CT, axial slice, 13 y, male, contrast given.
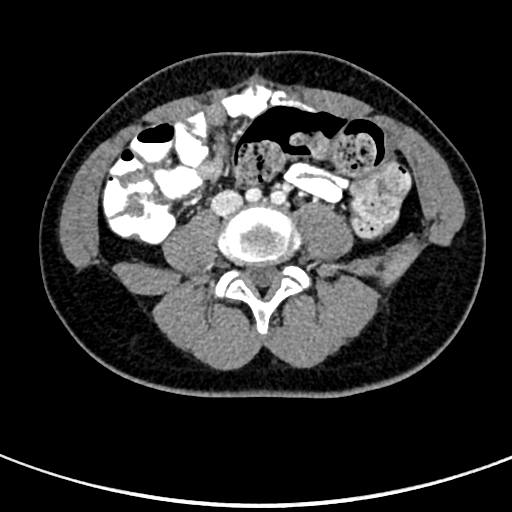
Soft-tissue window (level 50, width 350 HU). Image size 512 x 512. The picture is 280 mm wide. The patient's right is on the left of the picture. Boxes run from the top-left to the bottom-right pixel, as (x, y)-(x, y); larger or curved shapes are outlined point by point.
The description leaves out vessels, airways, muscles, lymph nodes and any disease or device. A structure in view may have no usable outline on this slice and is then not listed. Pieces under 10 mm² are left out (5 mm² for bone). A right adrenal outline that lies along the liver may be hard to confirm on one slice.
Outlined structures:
[{"structure": "large bowel", "location": ["outline (160, 121) (174, 125) (173, 144) (166, 155) (149, 167) (160, 192) (173, 205) (176, 224) (165, 241) (157, 245) (120, 237) (104, 215) (102, 192) (110, 167) (124, 146) (139, 130)", "outline (275, 105) (309, 112) (324, 110) (343, 116) (368, 117) (384, 129) (392, 156) (411, 174) (411, 186) (401, 203) (397, 221) (385, 235) (376, 241) (357, 236) (347, 212) (348, 189) (352, 180) (337, 173) (335, 165) (328, 161) (289, 158) (266, 186) (236, 185) (231, 166) (234, 142) (254, 117)"]},
{"structure": "small bowel", "location": ["outline (254, 84) (286, 92) (315, 109) (311, 111) (281, 103) (265, 107) (243, 121) (232, 134) (225, 171) (219, 179) (206, 183) (180, 201) (168, 197) (160, 187) (153, 166) (171, 151) (177, 133) (176, 123)", "outline (296, 162) (304, 162) (319, 166) (347, 179) (348, 183) (341, 199) (336, 202) (330, 202) (286, 181) (283, 178) (284, 173) (292, 164)"]},
{"structure": "bone", "location": ["outline (289, 266) (302, 270) (309, 281) (305, 287) (286, 296) (279, 302) (270, 314) (267, 321) (267, 329) (263, 333) (258, 330) (256, 317) (251, 307) (245, 301) (224, 294) (218, 295) (216, 292) (216, 287) (220, 279) (226, 273) (234, 272) (236, 274) (235, 278) (240, 280) (257, 299) (262, 302) (267, 302) (280, 288) (282, 280) (286, 276) (284, 270)", "outline (250, 208) (267, 208) (279, 212) (289, 220) (291, 230) (287, 239) (268, 226) (260, 223) (243, 232) (239, 237) (241, 247) (244, 251) (253, 252) (258, 256) (262, 254) (269, 256) (274, 255) (274, 258) (265, 261) (247, 261) (225, 253) (219, 246) (219, 240) (230, 221) (242, 211)"]},
{"structure": "body surface (skin)", "location": ["outline (272, 50) (321, 52) (372, 72) (414, 102) (459, 151) (479, 189) (485, 220) (485, 263) (471, 310) (453, 340) (426, 367) (398, 383) (346, 397) (193, 397) (153, 389) (125, 379) (101, 365) (76, 342) (58, 318) (46, 294) (40, 271) (38, 236) (42, 210) (52, 182) (68, 153) (90, 125) (127, 90) (157, 70) (210, 52) (265, 53)"]}]